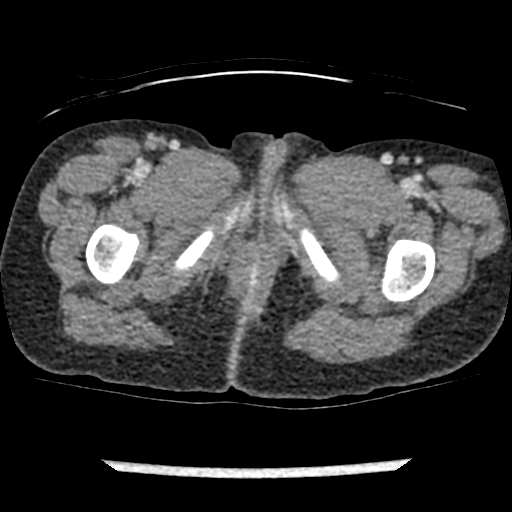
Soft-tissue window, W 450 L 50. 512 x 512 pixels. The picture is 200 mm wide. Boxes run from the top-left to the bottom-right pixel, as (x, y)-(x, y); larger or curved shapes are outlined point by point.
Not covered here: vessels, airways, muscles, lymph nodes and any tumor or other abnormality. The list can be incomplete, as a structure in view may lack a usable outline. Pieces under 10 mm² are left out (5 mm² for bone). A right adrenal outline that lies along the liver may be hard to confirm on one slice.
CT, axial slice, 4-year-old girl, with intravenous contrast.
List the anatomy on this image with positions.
Right proximal femur: outline (104, 225) (116, 227) (137, 238) (137, 245) (129, 265) (118, 279) (111, 282) (104, 282) (98, 279) (90, 269) (86, 257) (88, 242) (93, 234)
Left proximal femur: outline (399, 240) (425, 243) (432, 249) (434, 256) (433, 272) (426, 286) (416, 295) (402, 300) (387, 296) (383, 290) (388, 256) (392, 246)
Other bones: (176, 229)-(213, 269); outline (304, 229) (306, 229) (315, 238) (337, 272) (337, 277) (334, 280) (328, 281) (318, 272) (311, 262) (310, 257) (301, 240) (301, 232)
Outer skin contour: outline (113, 119) (146, 119) (176, 124) (203, 135) (214, 147) (228, 149) (234, 137) (259, 132) (272, 134) (277, 139) (285, 133) (302, 134) (325, 143) (334, 152) (387, 139) (425, 140) (473, 152) (492, 166) (510, 204) (507, 209) (511, 240) (507, 298) (510, 307) (485, 348) (456, 371) (422, 383) (342, 398) (300, 401) (234, 393) (174, 393) (59, 375) (42, 369) (19, 347) (1, 306) (5, 302) (0, 272) (0, 249) (5, 235) (1, 236) (1, 231) (28, 171) (42, 151) (72, 129)